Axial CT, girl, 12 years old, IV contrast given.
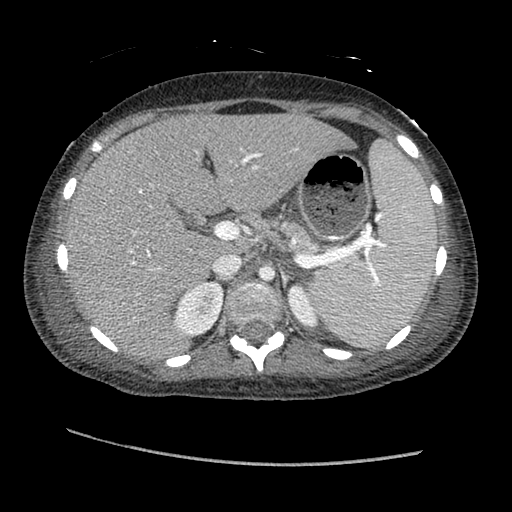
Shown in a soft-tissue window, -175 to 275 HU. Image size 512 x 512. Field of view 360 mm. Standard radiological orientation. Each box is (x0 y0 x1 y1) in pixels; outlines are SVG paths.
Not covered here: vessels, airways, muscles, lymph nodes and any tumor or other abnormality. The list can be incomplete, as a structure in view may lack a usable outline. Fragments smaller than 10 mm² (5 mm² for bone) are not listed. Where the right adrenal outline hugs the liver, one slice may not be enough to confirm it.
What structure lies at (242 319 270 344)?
Spinal canal.
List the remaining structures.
Liver: outline M278 113L301 114L319 120L347 135L355 147L335 149L317 156L283 196L265 209L213 216L206 225L207 234L227 244L230 249L216 257L209 267V276L186 288L175 304L173 324L188 336L190 340L186 349L176 355L153 359L125 350L86 314L74 289L67 234L72 203L84 174L115 141L170 116Z
Right kidney: (176 281 223 335)
Pancreas: outline M275 221H288L299 225L318 244L319 251L317 253H309L304 250L280 230L273 227L272 223Z
Left adrenal gland: (279 270 293 287)
Left kidney: (289 285 317 326)
Stomach: outline M333 153L350 154L364 164L370 201L367 214L351 234L327 239L319 236L304 217L299 193L302 180L311 166L320 158Z
Spleen: outline M376 139L386 140L397 147L423 177L435 220L436 246L429 282L416 311L383 342L363 347L343 340L328 328L314 309L306 285L318 270L340 268L360 259L376 239L377 207L369 163V151Z
Skeleton: (57 244 68 270); (63 178 76 198); outline M92 327H96L108 337L117 348V350L114 351L106 347L94 337L90 329Z; (92 142 101 151); (167 355 189 367); outline M276 332L283 334L284 338L282 344L270 351L265 356L263 359L261 370H258L252 359L247 354L237 350L230 342V339L236 335L239 338L244 339L247 345L259 349L266 344L268 342V338Z; (323 348 351 359); outline M407 325L410 327V330L407 335L393 347L387 348V343L395 334Z; outline M398 136L406 137L412 142L418 151L416 157L410 155L400 145L397 139Z; (429 184 442 203); (435 246 446 274)
Outer skin contour: outline M230 70L294 72L358 86L405 113L438 150L455 180L471 228L477 258V295L461 338L434 366L375 389L321 399L148 397L126 393L81 375L62 364L46 347L26 306L24 257L38 202L63 153L104 113L145 88L181 76Z